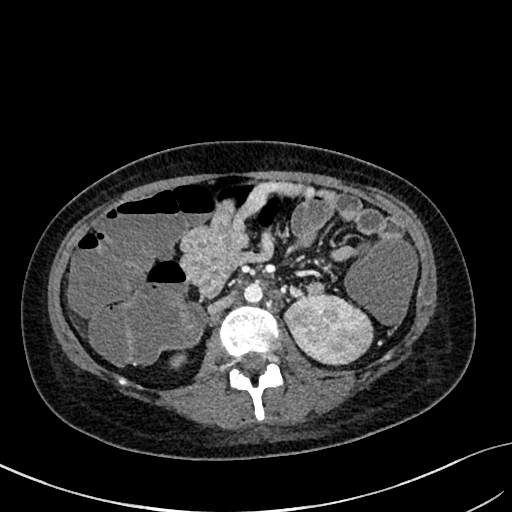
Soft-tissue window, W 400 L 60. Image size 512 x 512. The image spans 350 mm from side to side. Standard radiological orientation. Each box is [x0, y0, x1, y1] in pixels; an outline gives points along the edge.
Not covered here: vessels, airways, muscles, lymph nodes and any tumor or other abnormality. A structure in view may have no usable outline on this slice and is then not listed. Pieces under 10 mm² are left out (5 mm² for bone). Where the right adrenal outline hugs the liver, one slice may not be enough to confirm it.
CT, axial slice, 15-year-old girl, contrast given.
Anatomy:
- Large intestine: outline 189,183 202,185 209,191 213,209 205,220 183,234 174,245 173,254 187,278 187,298 205,311 206,331 193,347 166,349 150,365 118,367 88,343 90,319 74,311 68,302 72,253 83,234 112,205; outline 380,239 405,240 413,247 417,256 417,271 407,310 403,319 396,325 385,324 373,316 347,293 344,286 346,273 359,245
- Right kidney: [170, 353, 186, 368]
- Small intestine: outline 253,178 270,182 298,181 310,184 316,190 355,196 365,206 400,221 405,227 405,234 403,237 379,238 374,233 361,231 352,221 336,214 318,231 312,244 298,246 291,231 291,216 302,199 294,198 283,206 277,217 272,256 263,262 239,265 220,292 211,299 205,299 179,261 181,240 188,231 210,220 215,208 215,193 220,188; outline 314,279 320,281 324,285 326,290 324,292 307,295 298,299 293,297 290,293 291,286 293,285 302,290 305,290 309,283; [295, 269, 321, 277]; outline 342,246 351,246 355,248 355,250 351,256 336,261 333,260 330,254 331,252 336,248
- Spinal canal: outline 251,353 263,355 267,358 265,365 258,371 245,371 242,370 237,364 238,359
- Left kidney: outline 317,294 337,296 363,312 369,320 372,327 371,342 368,348 352,361 330,364 314,359 297,345 284,321 283,316 292,304
- Bones: outline 245,306 268,312 275,320 277,336 271,334 265,340 268,342 268,347 264,352 250,350 239,356 235,356 229,353 223,345 220,337 220,329 222,323 231,312; outline 271,363 275,364 278,367 282,382 274,387 266,387 261,393 261,404 263,408 264,417 263,419 259,420 255,414 254,403 251,395 247,390 238,389 231,385 230,372 233,369 236,369 239,373 248,378 251,385 254,388 256,388 259,384 259,377 266,371 267,366
- Skin surface: outline 220,140 274,140 347,154 400,176 436,206 463,255 475,307 475,340 471,357 461,378 441,400 411,419 349,443 306,453 228,461 175,459 120,449 70,426 45,403 28,368 20,323 26,271 43,232 76,195 121,166 169,148